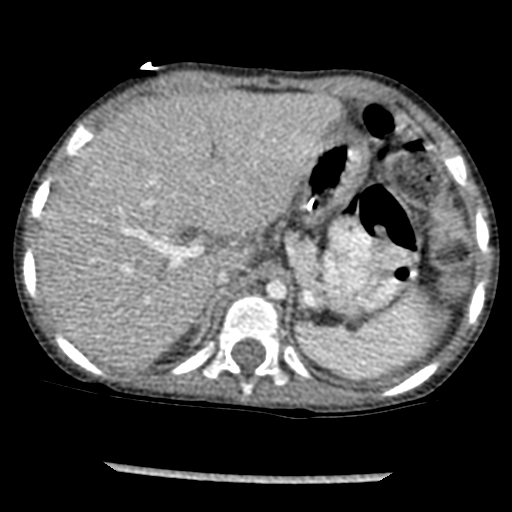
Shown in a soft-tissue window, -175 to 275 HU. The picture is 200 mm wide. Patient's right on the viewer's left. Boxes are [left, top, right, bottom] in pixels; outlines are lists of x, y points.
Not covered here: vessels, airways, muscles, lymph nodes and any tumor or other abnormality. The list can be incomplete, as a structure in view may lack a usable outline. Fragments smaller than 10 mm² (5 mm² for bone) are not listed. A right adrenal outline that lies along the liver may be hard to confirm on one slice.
Axial CT, girl aged 2, with intravenous and oral contrast.
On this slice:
Liver at outline 188,88 321,93 338,100 343,106 343,113 315,144 286,208 272,222 238,235 226,235 201,227 183,227 166,237 172,246 238,252 246,262 145,368 138,373 114,371 87,357 59,329 44,305 35,261 40,219 52,190 69,163 125,108 158,92. The right adrenal gland is at outline 214,299 216,299 216,301 210,311 211,319 209,326 202,337 196,343 193,344 192,340 201,324 198,321 209,302. Spinal canal at [230, 338, 268, 369]. The pancreas is at [284, 229, 319, 288]. The spleen is at outline 419,289 427,290 433,300 445,308 445,326 418,357 381,376 365,380 343,377 308,356 297,341 294,326 298,322 356,331. Small intestine at outline 378,146 386,146 390,151 383,169 385,184 409,211 415,224 421,251 420,275 409,291 368,317 348,319 333,311 304,311 297,302 297,294 318,286 323,273 328,225 363,177 368,160. Stomach: outline 345,122 354,124 365,138 365,163 334,211 320,223 307,226 298,210 304,173 324,138. Large intestine at outline 369,100 387,103 403,133 424,138 447,178 451,198 473,244 471,285 466,296 456,303 448,302 441,295 437,286 439,274 426,256 425,210 398,193 388,179 388,163 395,148 372,137 360,124 359,108. Skeleton at [23, 250, 36, 295]; [31, 179, 50, 217]; outline 59,336 71,344 91,364 97,368 100,371 100,373 94,373 75,362 60,347 57,341 57,338; [67, 125, 93, 155]; outline 211,342 213,343 213,347 207,358 200,365 192,370 183,373 177,374 174,371 182,363 206,348; outline 251,296 258,297 270,304 277,315 277,327 271,336 278,344 276,365 279,370 278,374 286,378 283,384 276,384 275,376 271,373 263,375 256,373 256,369 266,358 266,348 258,339 251,336 241,338 230,351 231,358 239,368 237,372 223,368 214,378 208,377 203,372 214,362 221,349 220,335 229,309 236,301; [244, 384, 251, 393]; [284, 346, 307, 375]; outline 432,364 436,365 434,371 419,384 395,394 385,394 387,391 398,386 415,373; [445, 156, 465, 185]; [469, 282, 484, 323]; [475, 210, 488, 251]. The outer skin contour is at outline 174,62 209,62 283,70 365,70 395,80 418,94 453,129 471,155 491,201 499,238 499,273 491,310 481,333 459,366 436,389 389,409 332,417 304,411 242,409 128,395 81,381 63,371 48,356 26,320 14,281 14,232 28,185 62,133 95,100 125,80.